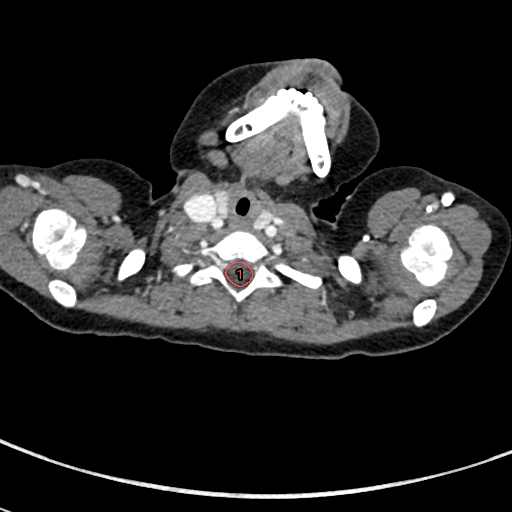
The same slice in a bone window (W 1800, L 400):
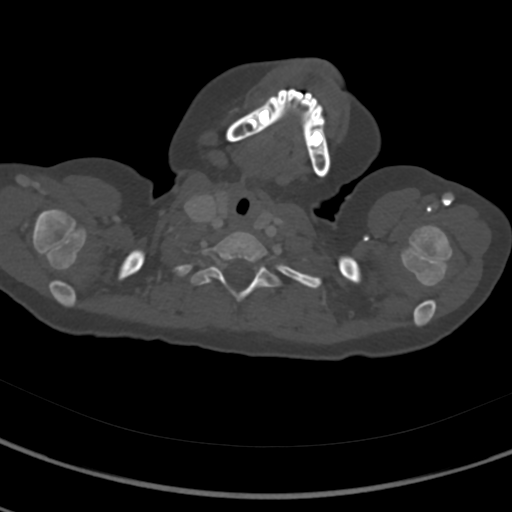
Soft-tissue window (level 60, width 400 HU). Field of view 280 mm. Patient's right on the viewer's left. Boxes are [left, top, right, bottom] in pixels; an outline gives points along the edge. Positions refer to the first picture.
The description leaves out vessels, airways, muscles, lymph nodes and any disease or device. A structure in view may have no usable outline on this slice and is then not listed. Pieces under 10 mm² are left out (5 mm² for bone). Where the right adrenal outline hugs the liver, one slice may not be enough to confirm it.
CT, axial slice, boy, 6 years old, contrast given.
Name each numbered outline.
1: spinal canal
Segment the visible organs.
Spinal canal: [225, 262, 252, 286]
Bones: [32, 209, 85, 269]; [49, 280, 75, 305]; outline 136,249 141,250 144,254 144,261 141,267 136,272 122,279 119,279 118,275 122,263 130,252; [174, 264, 191, 275]; outline 261,265 276,276 280,284 273,287 256,287 240,300 237,300 228,288 215,277 211,277 208,283 202,284 193,283 190,280 192,276 200,270 203,270 210,266 215,266 221,271 226,284 236,293 238,293 250,284; [207, 231, 266, 261]; outline 290,88 302,94 310,92 323,109 322,115 325,120 323,127 330,156 330,166 323,177 317,175 313,170 302,135 300,117 294,112 289,111 265,129 241,140 231,142 226,139 226,131 233,122 259,107 270,96 276,95 278,90; outline 279,264 286,265 292,269 311,276 316,276 321,280 321,283 316,288 308,287 278,270 276,268 276,265; [338, 256, 360, 283]; [401, 225, 451, 285]; [413, 300, 436, 325]
Skin surface: outline 290,59 317,59 333,68 375,122 381,164 412,166 455,182 489,201 510,219 510,260 488,296 459,326 425,347 387,356 305,359 247,355 152,339 68,333 43,322 1,292 1,163 50,166 84,158 106,159 131,168 155,188 164,189 172,178 170,147 173,137 199,92 232,68